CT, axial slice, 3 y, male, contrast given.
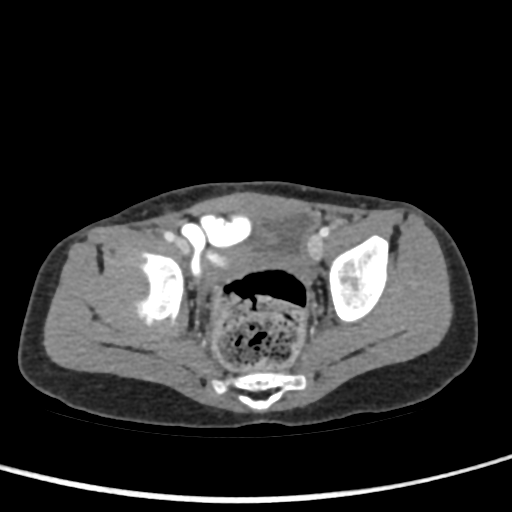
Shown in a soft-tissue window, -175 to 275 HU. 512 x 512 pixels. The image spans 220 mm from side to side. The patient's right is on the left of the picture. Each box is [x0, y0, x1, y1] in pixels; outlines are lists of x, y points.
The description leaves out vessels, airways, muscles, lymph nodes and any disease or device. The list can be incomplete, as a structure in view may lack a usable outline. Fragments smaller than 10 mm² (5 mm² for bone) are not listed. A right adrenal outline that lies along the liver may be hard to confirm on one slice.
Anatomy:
- Small intestine: outline 232,213 244,213 251,219 253,224 251,236 229,252 230,270 220,269 207,262 200,276 196,277 189,264 193,247 181,234 180,228 186,222 198,223 203,215 224,216
- Large intestine: outline 269,265 292,265 302,272 308,285 307,311 271,301 246,301 226,306 212,319 217,288 223,278 243,269
- Rectum: outline 254,303 273,304 304,312 305,327 301,345 296,357 287,367 230,370 216,358 212,349 212,335 219,316 228,308
- Urinary bladder: outline 297,210 305,210 314,214 319,223 304,242 304,258 302,260 241,266 236,266 232,262 231,253 252,239 257,219 262,213
- Skeleton: [138, 253, 182, 323]; outline 256,373 303,376 305,379 305,386 301,389 286,389 267,407 258,409 244,403 239,397 245,396 254,402 266,401 272,395 280,392 284,387 282,385 277,385 264,389 247,389 237,387 230,383 223,393 217,394 212,385 214,380 226,382 230,379 240,378; outline 375,235 387,242 386,280 383,289 367,313 352,321 343,320 336,312 330,289 332,264 340,255
- Outer skin contour: outline 246,181 292,182 396,200 418,208 438,222 452,238 464,260 475,297 477,342 464,370 427,399 391,411 315,425 258,425 222,430 163,427 91,415 49,397 27,380 18,358 20,333 36,276 56,245 81,228 153,196 197,184